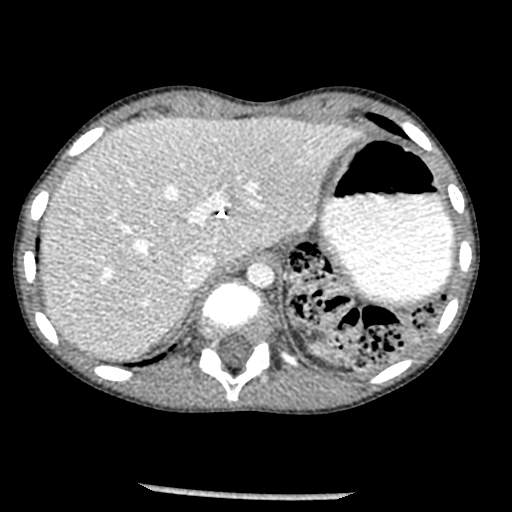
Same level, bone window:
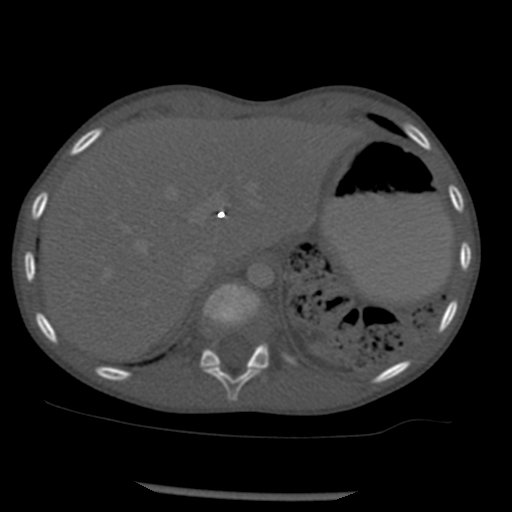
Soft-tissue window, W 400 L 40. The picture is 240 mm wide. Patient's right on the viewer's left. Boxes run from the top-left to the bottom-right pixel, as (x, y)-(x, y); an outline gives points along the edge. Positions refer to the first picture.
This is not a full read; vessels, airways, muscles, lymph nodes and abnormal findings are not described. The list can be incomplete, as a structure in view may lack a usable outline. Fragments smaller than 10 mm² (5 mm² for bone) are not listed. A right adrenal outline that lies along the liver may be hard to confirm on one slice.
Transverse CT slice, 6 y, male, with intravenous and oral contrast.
Outlined structures:
| Structure | Location |
|---|---|
| Spinal canal | (215, 331)-(250, 367) |
| Left lung | (368, 114)-(403, 135) |
| Liver | outline (164, 117) (282, 117) (346, 124) (361, 128) (362, 132) (327, 165) (319, 183) (311, 220) (303, 232) (286, 235) (275, 243) (219, 262) (191, 294) (179, 318) (155, 343) (126, 359) (101, 359) (67, 340) (46, 309) (40, 267) (44, 218) (56, 190) (93, 144) (126, 124) |
| Stomach | outline (370, 133) (395, 138) (428, 159) (441, 181) (453, 217) (456, 262) (450, 281) (438, 293) (407, 305) (384, 305) (362, 296) (338, 269) (315, 225) (323, 181) (330, 166) (347, 147) |
| Large intestine | outline (310, 234) (319, 239) (348, 287) (371, 304) (387, 309) (404, 309) (448, 292) (449, 298) (439, 319) (419, 342) (383, 367) (353, 372) (320, 359) (304, 344) (300, 331) (288, 316) (285, 303) (284, 250) (293, 240) |
| Right adrenal gland | outline (195, 293) (196, 296) (193, 303) (180, 326) (167, 340) (160, 343) (162, 339) (183, 316) (190, 305) |
| Bones | (23, 251)-(35, 282); (31, 191)-(48, 220); (35, 312)-(57, 343); (69, 127)-(103, 155); (95, 366)-(131, 381); outline (261, 343) (265, 343) (267, 345) (269, 363) (267, 367) (242, 385) (237, 394) (237, 399) (235, 400) (229, 400) (227, 398) (226, 389) (222, 383) (200, 367) (199, 364) (202, 351) (208, 348) (214, 351) (219, 358) (220, 369) (235, 379) (246, 370) (247, 361) (253, 353) (255, 347); (203, 283)-(261, 327); (283, 354)-(295, 364); (371, 360)-(411, 383); (402, 122)-(431, 150); (437, 299)-(458, 332); (448, 184)-(464, 212); (459, 241)-(471, 271) |
| Skin surface | outline (163, 86) (198, 86) (249, 100) (272, 100) (330, 86) (357, 87) (394, 100) (426, 125) (465, 185) (479, 237) (479, 265) (469, 305) (453, 338) (429, 367) (397, 389) (341, 411) (311, 415) (258, 411) (178, 413) (145, 407) (105, 393) (69, 373) (40, 347) (23, 319) (13, 276) (14, 238) (26, 196) (56, 153) (89, 119) (117, 100) |